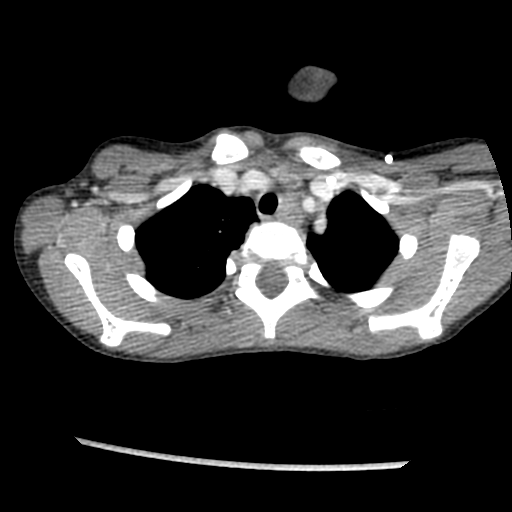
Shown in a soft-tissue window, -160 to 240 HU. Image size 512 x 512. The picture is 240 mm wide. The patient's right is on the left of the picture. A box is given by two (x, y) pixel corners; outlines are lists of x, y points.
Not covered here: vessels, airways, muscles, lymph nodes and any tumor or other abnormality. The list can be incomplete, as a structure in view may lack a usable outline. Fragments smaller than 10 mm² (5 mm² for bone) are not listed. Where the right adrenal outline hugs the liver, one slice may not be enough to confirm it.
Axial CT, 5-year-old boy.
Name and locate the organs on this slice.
Spinal canal: (256, 263)-(287, 297)
Right lung: outline (198, 182) (208, 182) (228, 195) (252, 196) (253, 209) (259, 220) (227, 259) (225, 277) (220, 285) (207, 295) (183, 300) (162, 293) (146, 279) (135, 248) (135, 229) (143, 218) (173, 203)
Left lung: outline (345, 191) (357, 194) (378, 213) (398, 240) (395, 255) (371, 286) (352, 292) (339, 291) (328, 282) (307, 245) (311, 235) (320, 235) (325, 231) (328, 207) (336, 196)
Esophagus: (266, 208)-(295, 223)
Skeleton: outline (70, 253) (81, 256) (87, 262) (96, 296) (103, 306) (115, 317) (127, 321) (154, 324) (163, 323) (170, 328) (169, 332) (161, 334) (150, 331) (133, 330) (126, 332) (117, 345) (108, 345) (104, 343) (101, 340) (103, 333) (101, 320) (81, 284) (64, 262) (66, 256); (117, 225)-(134, 251); outline (127, 274) (137, 274) (148, 282) (155, 291) (154, 296) (156, 300) (149, 301) (135, 292) (126, 278); (157, 179)-(191, 208); (212, 133)-(247, 164); (226, 258)-(235, 274); outline (247, 263) (255, 263) (260, 266) (254, 282) (260, 293) (268, 299) (277, 297) (285, 289) (289, 282) (285, 269) (291, 265) (301, 268) (303, 276) (316, 295) (316, 297) (309, 297) (296, 303) (285, 311) (278, 318) (274, 326) (274, 336) (272, 338) (264, 335) (264, 324) (257, 313) (235, 293) (240, 286) (238, 279) (241, 268); (242, 223)-(306, 263); (300, 147)-(339, 169); (309, 263)-(326, 285); (350, 287)-(391, 308); (361, 190)-(388, 213); outline (454, 234) (474, 238) (478, 242) (479, 248) (477, 255) (462, 274) (457, 287) (441, 313) (441, 332) (433, 337) (423, 338) (418, 329) (411, 325) (372, 331) (368, 322) (371, 316) (402, 314) (422, 307) (431, 299) (440, 284) (450, 238); (400, 234)-(417, 258)
Outer skin contour: outline (228, 126) (311, 132) (378, 150) (403, 149) (451, 138) (471, 138) (480, 142) (491, 157) (510, 208) (510, 291) (451, 338) (394, 358) (350, 359) (263, 352) (153, 363) (115, 358) (89, 348) (44, 308) (20, 271) (14, 251) (14, 228) (23, 203) (36, 191) (72, 176) (99, 146) (113, 138) (142, 136) (181, 141); (293, 68)-(331, 99)